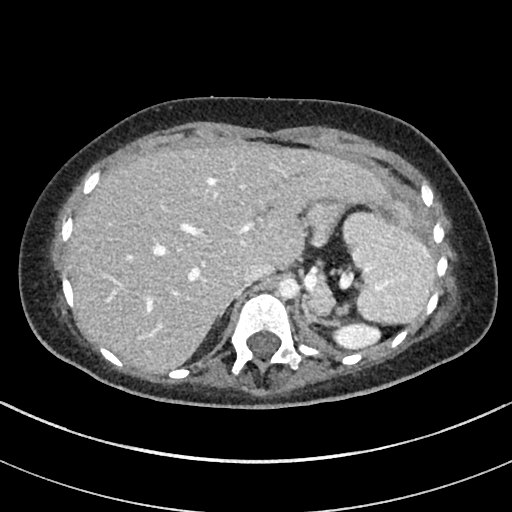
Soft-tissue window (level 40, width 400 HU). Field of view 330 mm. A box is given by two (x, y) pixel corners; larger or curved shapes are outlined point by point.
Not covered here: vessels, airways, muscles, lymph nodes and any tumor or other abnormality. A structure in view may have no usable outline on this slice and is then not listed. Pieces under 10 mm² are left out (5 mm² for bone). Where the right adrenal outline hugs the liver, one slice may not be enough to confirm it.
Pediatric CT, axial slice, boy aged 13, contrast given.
On this slice:
Spinal canal: (249, 331)-(279, 355). Liver at outline (208, 147) (277, 147) (328, 154) (369, 172) (388, 194) (364, 200) (329, 196) (310, 200) (297, 214) (304, 237) (301, 253) (286, 264) (260, 262) (249, 266) (242, 283) (225, 299) (195, 349) (172, 369) (149, 371) (127, 362) (99, 342) (86, 327) (69, 272) (72, 232) (89, 196) (117, 169) (148, 154). Spleen at outline (354, 212) (369, 213) (414, 235) (429, 251) (433, 261) (433, 282) (425, 304) (411, 320) (402, 323) (371, 321) (360, 313) (358, 296) (366, 283) (354, 264) (343, 235) (344, 221). Stomach: (306, 199)-(347, 246). Pancreas at outline (318, 259) (320, 259) (323, 262) (325, 280) (335, 298) (333, 308) (331, 312) (327, 315) (318, 315) (313, 313) (308, 307) (307, 303) (308, 296) (313, 291) (317, 282) (317, 274) (319, 268) (316, 261); (335, 301)-(349, 316). Right adrenal gland at outline (246, 283) (246, 287) (237, 299) (235, 297) (225, 307) (221, 316) (219, 317) (220, 311) (225, 302). Left adrenal gland at outline (302, 298) (305, 298) (304, 302) (306, 308) (311, 314) (321, 319) (337, 320) (339, 321) (339, 325) (329, 325) (316, 321) (313, 321) (308, 324) (301, 305). Left kidney: (333, 323)-(380, 348). Bones: (62, 219)-(72, 240); (63, 280)-(73, 305); (84, 173)-(98, 193); (101, 348)-(121, 365); (169, 369)-(188, 378); outline (263, 294) (277, 299) (284, 307) (292, 345) (294, 351) (300, 357) (298, 367) (292, 368) (287, 362) (271, 361) (282, 340) (276, 333) (266, 328) (255, 331) (246, 338) (245, 344) (252, 356) (235, 373) (232, 370) (238, 355) (232, 342) (232, 337) (245, 304); (300, 345)-(317, 354); (343, 354)-(360, 364); (392, 331)-(406, 346); (422, 186)-(432, 205); (427, 294)-(437, 313); (433, 224)-(443, 242); (437, 258)-(446, 275). The skin surface is at outline (201, 96) (311, 98) (347, 102) (395, 116) (423, 133) (444, 154) (466, 185) (491, 242) (497, 272) (497, 302) (493, 319) (484, 335) (454, 359) (392, 387) (349, 399) (269, 410) (175, 405) (137, 397) (98, 381) (49, 351) (26, 319) (18, 284) (20, 244) (36, 200) (68, 160) (121, 120) (155, 104).